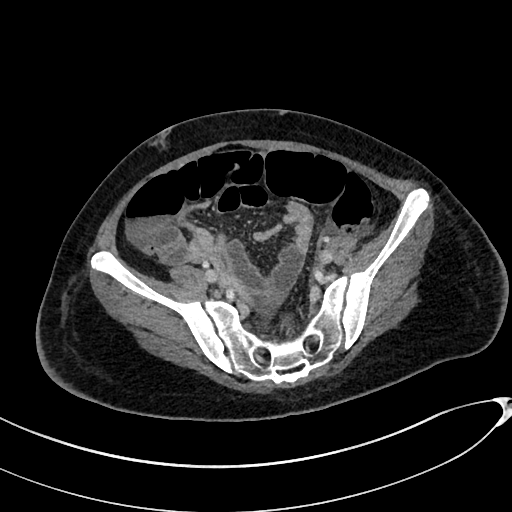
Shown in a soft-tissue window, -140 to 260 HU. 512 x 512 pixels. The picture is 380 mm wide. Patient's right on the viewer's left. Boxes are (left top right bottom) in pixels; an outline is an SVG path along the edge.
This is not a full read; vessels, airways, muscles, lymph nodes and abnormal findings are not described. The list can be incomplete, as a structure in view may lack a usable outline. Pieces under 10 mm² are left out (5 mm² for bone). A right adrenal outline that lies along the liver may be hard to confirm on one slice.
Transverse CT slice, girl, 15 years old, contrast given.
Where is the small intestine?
Outline M235 148L262 153V183L271 198L269 204L265 208L243 205L229 213H220L209 205L192 211L187 216L191 223L237 238L250 261L265 277L276 264L277 254L291 242L298 223L295 221L287 225L263 241H255L252 232L276 225L288 201L303 204L313 215L311 238L302 269L268 325L233 289L220 281L207 257L201 263L165 266L134 245L162 232L182 210L186 196L178 171L181 164L203 154Z.
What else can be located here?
Large intestine: outline M172 169L177 171L184 196L181 209L156 234L141 241H129L125 234L123 219L124 209L128 201L147 180Z; outline M274 149L325 154L365 177L371 183L378 202V214L371 230L363 236L331 233L324 227L331 207L329 204L318 207L297 199L271 195L264 184V154Z; outline M286 311L292 312L297 316V321L292 328L283 327L278 320L280 314Z
Bones: outline M99 252L110 253L131 274L162 296L180 303L199 302L218 337V327L206 309L208 301L229 304L237 311L239 323L246 332L263 343L274 345L299 339L319 313L326 289L344 276L347 282L339 312V344L326 362L312 368L307 375L292 382L283 380L276 383L270 378L252 379L238 371L230 349L221 337L223 354L231 369L227 372L206 356L177 311L92 267L91 259Z with a hole M310 333L320 337V345L313 352H305L301 341Z with a hole M258 345L270 350L273 364L268 369L253 360L252 352Z with a hole M302 362L305 366L298 372L283 375L275 372Z; outline M420 188L428 195L427 206L375 273L370 284L364 324L357 338L346 348V333L342 318L346 306V292L350 277L354 273L364 271L376 259L390 238L408 195Z
Skin surface: outline M259 108L304 112L345 124L407 154L431 171L483 229L509 276V302L493 339L472 355L444 361L350 401L310 413L260 421H198L135 415L104 407L61 387L47 374L38 356L36 323L60 246L85 203L125 156L162 130L200 116Z